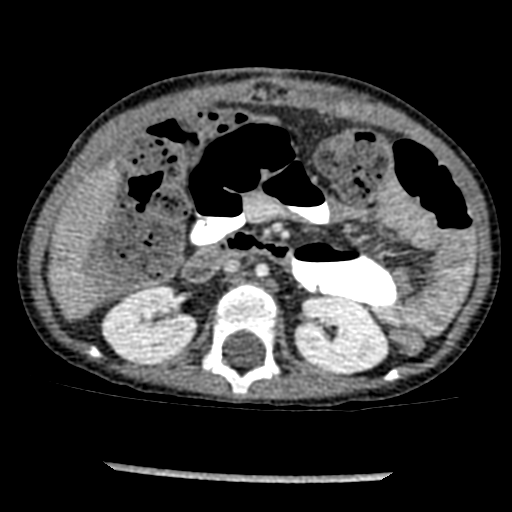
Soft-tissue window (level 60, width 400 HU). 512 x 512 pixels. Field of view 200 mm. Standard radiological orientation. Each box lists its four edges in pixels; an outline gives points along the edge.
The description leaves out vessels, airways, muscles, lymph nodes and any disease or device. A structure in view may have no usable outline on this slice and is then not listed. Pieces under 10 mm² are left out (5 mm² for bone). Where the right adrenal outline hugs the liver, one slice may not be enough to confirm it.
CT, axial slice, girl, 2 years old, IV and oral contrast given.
Anatomy:
- Liver: outline (105, 163) (114, 167) (115, 194) (91, 235) (82, 258) (83, 270) (98, 294) (98, 301) (86, 315) (69, 320) (60, 311) (50, 288) (52, 236) (68, 197) (89, 172)
- Large bowel: outline (196, 106) (245, 108) (273, 114) (276, 119) (245, 121) (202, 144) (193, 162) (185, 168) (185, 186) (192, 211) (185, 225) (183, 254) (178, 268) (167, 278) (110, 300) (100, 292) (89, 274) (86, 256) (118, 198) (120, 150) (130, 136) (154, 116); outline (353, 124) (369, 126) (382, 133) (387, 141) (389, 169) (376, 192) (376, 206) (373, 209) (356, 209) (346, 205) (312, 160) (313, 149) (319, 140); left=388, top=328, right=426, bottom=356
- Right kidney: outline (152, 286) (172, 287) (176, 291) (178, 306) (165, 315) (170, 318) (179, 311) (187, 312) (194, 318) (196, 329) (190, 341) (177, 353) (160, 361) (137, 363) (122, 357) (108, 345) (102, 334) (102, 322) (121, 301)
- Duodenum: outline (240, 231) (289, 245) (292, 248) (290, 261) (286, 264) (281, 264) (264, 255) (252, 253) (227, 259) (203, 281) (191, 281) (181, 274) (184, 263) (196, 251)
- Small bowel: outline (251, 123) (284, 127) (314, 178) (342, 207) (355, 214) (374, 212) (379, 207) (381, 193) (394, 169) (394, 137) (415, 138) (442, 158) (459, 182) (471, 208) (475, 226) (475, 263) (471, 282) (461, 303) (437, 335) (430, 337) (407, 322) (387, 326) (366, 302) (350, 295) (313, 291) (296, 278) (296, 247) (303, 242) (321, 239) (363, 251) (403, 278) (410, 290) (425, 281) (430, 270) (428, 256) (410, 245) (376, 213) (321, 225) (287, 219) (244, 222) (206, 243) (191, 241) (190, 228) (196, 215) (188, 189) (189, 174) (210, 142)
- Vertebral canal: left=224, top=331, right=264, bottom=364
- Left kidney: outline (319, 296) (351, 300) (366, 309) (381, 328) (388, 344) (387, 354) (381, 362) (364, 371) (338, 373) (323, 369) (302, 355) (294, 338) (295, 330) (303, 320) (302, 304) (307, 298)
- Bone: left=92, top=348, right=99, bottom=355; outline (241, 285) (259, 288) (272, 299) (275, 315) (270, 328) (273, 335) (270, 345) (278, 372) (273, 373) (269, 378) (255, 379) (244, 393) (236, 393) (232, 384) (224, 376) (214, 373) (210, 368) (205, 369) (203, 363) (214, 343) (214, 328) (219, 317) (218, 304) (227, 293) with a hole (242, 328) (260, 337) (267, 347) (267, 352) (263, 366) (240, 378) (222, 363) (221, 345) (228, 334); left=386, top=371, right=395, bottom=379
- Body surface (skin): outline (242, 66) (319, 70) (382, 88) (416, 108) (438, 126) (467, 155) (481, 175) (493, 202) (501, 240) (497, 288) (489, 312) (473, 340) (458, 358) (428, 383) (390, 399) (331, 409) (236, 405) (168, 397) (121, 387) (71, 365) (52, 351) (32, 326) (18, 287) (18, 246) (36, 197) (78, 135) (101, 112) (139, 88) (182, 74)